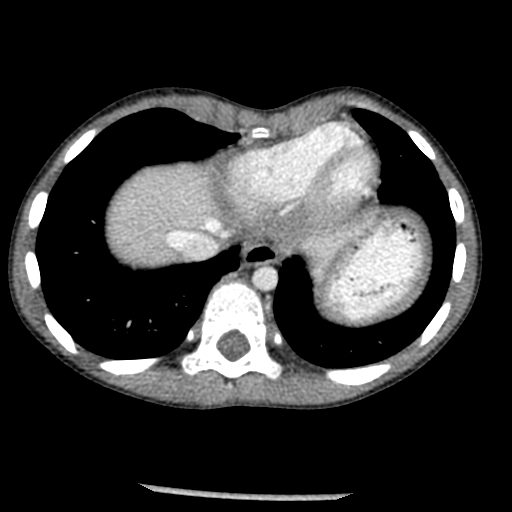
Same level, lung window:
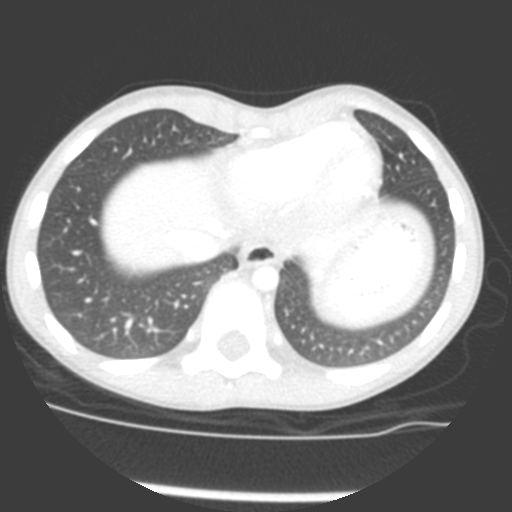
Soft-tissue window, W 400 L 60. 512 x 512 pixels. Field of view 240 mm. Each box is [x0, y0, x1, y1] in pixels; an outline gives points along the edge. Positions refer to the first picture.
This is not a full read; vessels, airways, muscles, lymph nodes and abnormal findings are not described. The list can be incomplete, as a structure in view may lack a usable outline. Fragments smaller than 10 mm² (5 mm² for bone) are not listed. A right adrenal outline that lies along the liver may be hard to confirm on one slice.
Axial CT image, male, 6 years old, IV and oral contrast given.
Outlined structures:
The spinal canal is at [217, 329, 247, 361]. Right lung: outline 152,108 177,110 196,122 234,134 236,138 209,155 145,164 124,178 110,195 103,211 102,235 108,253 122,268 145,272 204,262 236,247 238,265 211,286 199,315 174,348 153,357 116,359 81,345 54,316 42,289 36,240 48,197 65,167 108,126. The left lung is at outline 357,108 379,114 397,125 431,162 447,194 455,228 455,249 443,300 417,337 378,361 349,367 325,367 300,356 285,339 274,317 274,294 285,260 294,256 301,259 310,280 312,303 317,313 322,319 347,328 372,326 408,310 423,293 433,263 433,241 425,220 418,213 411,221 405,220 402,216 404,205 384,202 379,196 381,159 373,139 353,116. Heart at outline 340,120 357,126 379,156 381,173 372,198 347,219 332,225 287,228 270,239 256,239 240,233 232,222 220,186 219,172 224,160 236,152 285,142 327,122. Esophagus: [241, 242, 279, 267]. Liver: outline 181,162 197,164 210,172 219,191 222,216 207,217 201,228 179,228 164,234 163,242 188,260 151,265 124,263 115,256 106,236 106,215 114,194 139,168; outline 376,206 381,207 377,210 375,218 368,225 353,233 314,278 310,273 306,256 302,252 291,252 284,245 285,235 289,231 309,231 337,226 347,222 363,209. The stomach is at outline 392,207 413,212 427,229 429,258 421,283 399,311 383,319 364,325 345,325 328,320 315,304 315,287 320,276 348,242 372,225 381,211. Skeleton: [25, 252, 39, 287]; [28, 192, 46, 227]; outline 47,314 51,316 70,336 75,348 74,353 67,350 50,331 45,320 45,316; [64, 130, 95, 162]; [100, 359, 155, 374]; outline 231,283 244,285 253,291 259,301 262,323 265,326 265,350 268,357 279,367 279,373 274,378 253,370 236,377 226,376 211,368 193,374 184,370 184,358 193,354 202,340 202,325 214,292 with a hole 234,328 247,337 250,350 238,360 230,362 215,345 223,333; [188, 331, 193, 339]; [250, 128, 267, 137]; [274, 334, 281, 343]; [328, 364, 389, 385]; [409, 131, 435, 159]; outline 445,303 449,303 450,305 447,316 436,333 426,343 421,345 420,343 425,329; [449, 188, 464, 222]; [453, 243, 466, 281]. The outer skin contour is at outline 339,86 372,92 425,129 458,171 476,211 481,236 481,275 477,293 456,331 422,366 376,393 335,407 186,409 136,399 86,378 57,358 27,329 14,307 8,283 8,252 14,221 26,192 42,167 82,124 115,102 151,89 198,89 265,108.